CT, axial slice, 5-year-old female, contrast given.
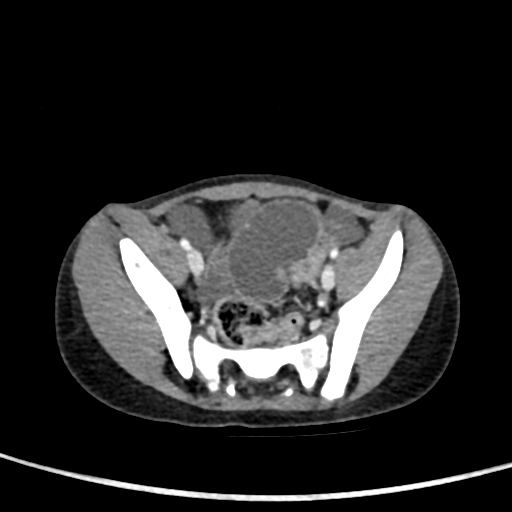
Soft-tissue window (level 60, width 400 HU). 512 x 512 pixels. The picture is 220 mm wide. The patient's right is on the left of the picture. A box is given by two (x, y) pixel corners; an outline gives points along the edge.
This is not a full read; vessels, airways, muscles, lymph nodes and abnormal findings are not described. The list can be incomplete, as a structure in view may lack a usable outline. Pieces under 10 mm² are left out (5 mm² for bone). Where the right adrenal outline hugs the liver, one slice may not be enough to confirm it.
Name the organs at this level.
Small intestine, large intestine and urinary bladder.
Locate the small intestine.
Outline (279, 199) (305, 201) (322, 213) (330, 204) (335, 204) (352, 213) (363, 226) (365, 234) (345, 245) (330, 246) (318, 242) (307, 257) (287, 267) (289, 289) (275, 301) (263, 303) (235, 292) (211, 302) (203, 288) (207, 261) (188, 238) (173, 233) (167, 213) (178, 205) (197, 205) (204, 211) (215, 234) (228, 239) (253, 210).
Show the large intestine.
Outline (231, 295) (242, 296) (264, 306) (269, 310) (270, 317) (298, 311) (303, 316) (301, 329) (290, 341) (257, 342) (249, 347) (232, 347) (222, 340) (213, 320) (213, 311) (217, 302); outline (321, 245) (327, 248) (327, 255) (321, 272) (317, 278) (317, 289) (306, 284) (302, 284) (294, 289) (291, 286) (289, 280) (290, 267) (298, 262) (309, 258) (317, 247).
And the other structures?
Urinary bladder: (228, 199)-(260, 231)
Skeleton: outline (124, 238) (130, 239) (141, 250) (176, 291) (190, 324) (188, 351) (192, 373) (188, 378) (184, 377) (175, 366) (155, 316) (126, 273) (119, 245); outline (321, 334) (326, 339) (326, 360) (324, 365) (317, 369) (315, 380) (308, 388) (302, 383) (300, 373) (292, 363) (281, 365) (273, 375) (266, 378) (255, 378) (246, 374) (234, 359) (225, 357) (217, 364) (217, 388) (212, 390) (208, 385) (210, 381) (196, 366) (194, 359) (193, 344) (198, 336) (227, 350) (246, 350) (282, 348) (305, 342); (227, 385)-(234, 394); (286, 390)-(291, 395); outline (398, 230) (402, 236) (402, 259) (398, 275) (366, 322) (342, 395) (329, 400) (321, 394) (321, 391) (330, 370) (333, 338) (339, 323) (338, 312) (373, 277) (392, 235)
Outer skin contour: outline (228, 174) (290, 176) (357, 198) (398, 204) (418, 214) (432, 228) (455, 272) (460, 316) (448, 364) (425, 394) (399, 409) (342, 424) (290, 429) (205, 428) (153, 421) (121, 412) (95, 398) (78, 383) (61, 356) (54, 317) (58, 273) (78, 231) (96, 212) (111, 204) (138, 200) (190, 182)